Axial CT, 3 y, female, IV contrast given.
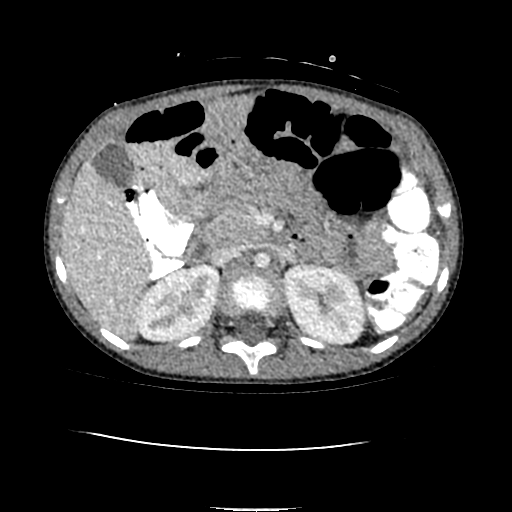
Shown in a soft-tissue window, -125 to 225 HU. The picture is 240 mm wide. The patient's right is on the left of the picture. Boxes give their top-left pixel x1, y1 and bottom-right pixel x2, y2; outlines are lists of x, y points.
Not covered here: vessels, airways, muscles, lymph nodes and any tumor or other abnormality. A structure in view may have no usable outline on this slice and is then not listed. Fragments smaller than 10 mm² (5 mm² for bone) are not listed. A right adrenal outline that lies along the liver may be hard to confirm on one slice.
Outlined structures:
| Label | Position |
|---|---|
| Liver | outline [85, 162, 98, 179, 119, 192, 147, 258, 147, 282, 136, 309, 137, 335, 134, 339, 112, 331, 88, 310, 76, 293, 66, 268, 62, 248, 64, 215, 75, 178] |
| Gallbladder | outline [109, 141, 121, 143, 130, 154, 134, 167, 134, 174, 131, 180, 125, 185, 111, 185, 105, 182, 90, 167, 89, 162, 93, 153, 101, 145] |
| Small intestine | outline [263, 87, 285, 88, 347, 110, 363, 112, 392, 133, 392, 146, 357, 145, 329, 153, 316, 163, 308, 179, 312, 192, 330, 212, 344, 219, 362, 219, 366, 232, 387, 244, 393, 263, 390, 271, 356, 279, 335, 267, 302, 257, 291, 242, 277, 244, 269, 241, 270, 236, 285, 229, 287, 220, 267, 209, 240, 206, 201, 219, 172, 223, 156, 188, 135, 180, 134, 160, 121, 135, 136, 116, 175, 103, 240, 94] |
| Large intestine | outline [133, 184, 150, 186, 155, 190, 157, 199, 170, 224, 178, 225, 186, 222, 194, 224, 183, 252, 183, 265, 153, 281, 149, 278, 150, 266, 144, 244, 121, 193, 124, 187]; outline [357, 147, 394, 150, 418, 176, 430, 207, 427, 230, 436, 241, 439, 252, 435, 279, 409, 317, 400, 326, 380, 335, 368, 320, 364, 289, 368, 281, 396, 270, 392, 249, 384, 239, 366, 229, 366, 224, 373, 217, 370, 213, 339, 215, 321, 201, 310, 184, 321, 160] |
| Right kidney | outline [204, 264, 214, 267, 219, 276, 215, 305, 205, 323, 192, 334, 176, 340, 153, 341, 143, 337, 138, 329, 137, 318, 140, 302, 146, 292, 174, 271] |
| Duodenum | outline [205, 232, 210, 233, 214, 237, 213, 247, 209, 256, 202, 262, 189, 265, 187, 264, 185, 261, 185, 255, 191, 242, 196, 236] |
| Pancreas | outline [244, 207, 251, 209, 254, 221, 266, 228, 265, 233, 253, 241, 218, 246, 216, 244, 215, 236, 210, 231, 205, 231, 203, 227, 210, 220, 222, 214] |
| Spinal canal | outline [245, 314, 256, 314, 264, 319, 267, 325, 267, 332, 264, 337, 259, 341, 254, 343, 247, 343, 237, 335, 235, 330, 236, 321, 239, 317] |
| Left kidney | outline [302, 263, 335, 270, 354, 281, 365, 314, 363, 330, 356, 340, 347, 344, 327, 343, 307, 335, 298, 326, 290, 311, 284, 278, 289, 268] |
| Bones | x1=56 y1=259 x2=65 y2=279; x1=102 y1=330 x2=127 y2=348; x1=181 y1=336 x2=198 y2=347; outline [229, 342, 242, 342, 250, 347, 253, 347, 262, 342, 268, 342, 272, 344, 275, 349, 272, 353, 264, 355, 259, 359, 257, 362, 257, 369, 253, 373, 250, 371, 247, 364, 240, 356, 236, 353, 224, 350, 224, 345]; outline [240, 281, 260, 283, 262, 285, 266, 296, 266, 302, 262, 307, 258, 308, 255, 306, 244, 306, 238, 302, 235, 296, 234, 286]; x1=303 y1=338 x2=320 y2=347; x1=373 y1=337 x2=395 y2=353; x1=438 y1=270 x2=447 y2=289; x1=439 y1=205 x2=449 y2=215 |
| Skin surface | outline [222, 79, 313, 83, 359, 94, 411, 116, 426, 130, 441, 153, 461, 210, 463, 251, 459, 275, 451, 298, 433, 327, 414, 346, 381, 369, 350, 379, 303, 385, 218, 385, 159, 379, 134, 371, 103, 352, 78, 330, 60, 305, 46, 269, 44, 217, 52, 181, 73, 142, 90, 122, 116, 104] |